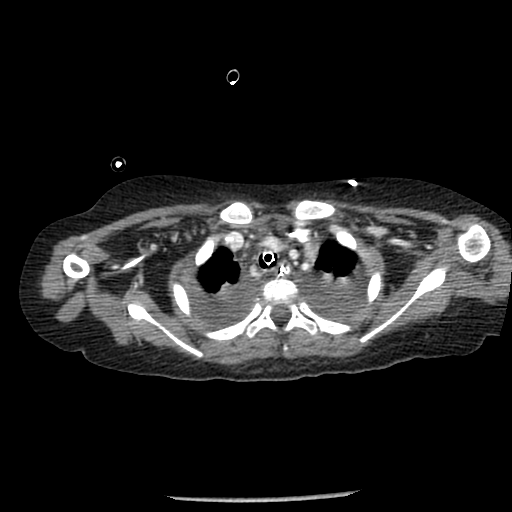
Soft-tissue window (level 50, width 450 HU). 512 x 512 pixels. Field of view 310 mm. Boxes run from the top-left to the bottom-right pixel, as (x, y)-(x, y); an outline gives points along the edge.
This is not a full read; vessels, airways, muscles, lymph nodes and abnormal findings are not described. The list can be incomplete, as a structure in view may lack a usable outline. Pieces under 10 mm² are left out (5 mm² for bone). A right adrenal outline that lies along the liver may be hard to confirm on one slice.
Axial CT, female aged 8, contrast-enhanced.
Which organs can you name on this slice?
Vertebral canal, right lung, left lung and esophagus.
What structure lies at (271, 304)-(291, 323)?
Vertebral canal.
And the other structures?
- Right lung: (199, 248)-(238, 291)
- Left lung: (316, 240)-(356, 275)
- Esophagus: (275, 261)-(291, 278)
- Bone: (63, 254)-(89, 278); outline (129, 304) (140, 305) (156, 322) (176, 338) (202, 354) (198, 356) (183, 348) (157, 325) (144, 319) (137, 320) (133, 318) (128, 311); (173, 284)-(189, 314); outline (208, 239) (212, 239) (214, 243) (211, 254) (203, 262) (197, 264) (195, 261) (196, 254); outline (257, 303) (260, 305) (261, 309) (259, 313) (247, 324) (250, 325) (254, 322) (261, 315) (264, 308) (269, 305) (271, 307) (269, 317) (273, 322) (275, 329) (265, 326) (260, 328) (250, 337) (246, 333) (248, 327) (246, 326) (241, 333) (227, 340) (218, 340) (207, 335) (210, 332) (214, 332) (235, 325) (242, 321) (250, 313); (220, 202)-(251, 224); (264, 279)-(297, 300); outline (302, 302) (304, 302) (309, 309) (319, 317) (346, 325) (349, 328) (346, 331) (338, 334) (332, 334) (326, 331) (322, 331) (317, 324) (315, 325) (317, 330) (313, 334) (306, 329) (297, 326) (294, 326) (291, 329) (287, 330) (286, 326) (292, 316) (290, 307) (292, 305) (295, 305) (298, 311) (305, 318) (312, 322) (315, 321) (312, 317) (307, 315) (300, 309) (300, 304); (295, 200)-(334, 220); (336, 232)-(356, 248); outline (438, 268) (445, 269) (444, 280) (440, 285) (417, 297) (395, 319) (365, 341) (363, 342) (360, 340) (365, 335) (379, 327) (398, 312) (411, 299) (420, 282) (428, 274); (368, 273)-(380, 301); (458, 224)-(490, 261)
- Body surface (skin): outline (159, 174) (254, 184) (388, 176) (422, 180) (453, 190) (489, 208) (510, 225) (510, 298) (501, 324) (477, 348) (462, 355) (411, 359) (370, 371) (329, 373) (285, 381) (193, 381) (128, 373) (102, 367) (45, 340) (26, 319) (19, 300) (20, 276) (36, 237) (57, 220) (87, 209) (118, 183)